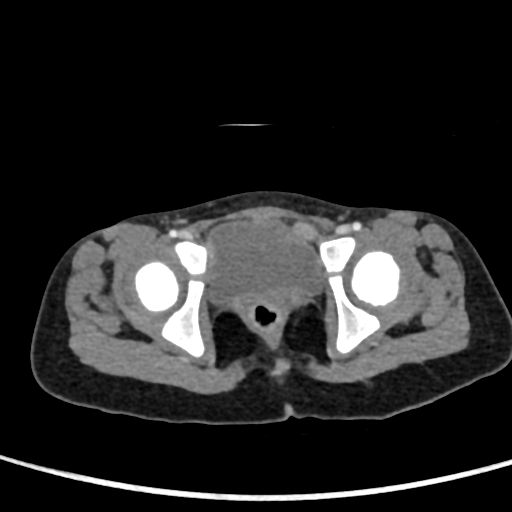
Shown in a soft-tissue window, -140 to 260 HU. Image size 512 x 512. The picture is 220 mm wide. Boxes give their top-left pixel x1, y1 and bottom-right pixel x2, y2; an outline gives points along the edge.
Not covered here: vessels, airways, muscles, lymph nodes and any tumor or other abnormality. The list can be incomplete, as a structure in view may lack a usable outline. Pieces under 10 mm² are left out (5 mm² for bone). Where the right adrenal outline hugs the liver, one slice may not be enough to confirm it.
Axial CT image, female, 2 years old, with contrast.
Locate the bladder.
Outline [269, 220, 282, 221, 296, 237, 316, 251, 322, 267, 321, 292, 310, 296, 271, 292, 230, 299, 221, 305, 212, 304, 209, 288, 218, 265, 218, 255, 210, 236, 212, 229, 227, 222].
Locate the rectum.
Outline [258, 301, 271, 302, 276, 304, 281, 309, 282, 323, 280, 328, 275, 333, 262, 333, 255, 329, 250, 323, 248, 311, 250, 307, 255, 302].
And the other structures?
Upper right femur: outline [151, 262, 164, 264, 172, 272, 178, 287, 178, 296, 175, 303, 171, 307, 160, 311, 152, 311, 147, 308, 140, 300, 135, 286, 135, 277, 137, 272, 141, 267]
Large bowel: x1=266 y1=294 x2=302 y2=313
Small bowel: x1=292 y1=221 x2=317 y2=240
Upper left femur: outline [375, 250, 386, 252, 392, 256, 397, 263, 400, 273, 399, 292, 394, 300, 385, 306, 374, 306, 360, 300, 350, 286, 353, 268, 356, 263, 364, 254]
Remaining bones: outline [191, 280, 200, 281, 203, 284, 198, 306, 198, 327, 203, 344, 203, 352, 199, 356, 192, 355, 162, 335, 163, 327, 169, 318, 185, 303, 188, 294, 188, 285]; outline [186, 241, 202, 246, 206, 250, 205, 269, 203, 272, 198, 274, 192, 274, 180, 261, 180, 258, 175, 250, 175, 247, 177, 244]; outline [340, 238, 352, 238, 355, 243, 353, 251, 341, 270, 328, 271, 321, 258, 320, 245, 323, 242, 336, 240]; outline [334, 276, 341, 277, 343, 290, 349, 302, 353, 306, 374, 316, 379, 322, 379, 327, 377, 329, 346, 352, 341, 352, 336, 346, 338, 338, 338, 310, 336, 299, 329, 281, 329, 279]
Body surface (skin): outline [250, 191, 294, 192, 347, 205, 417, 210, 450, 222, 473, 245, 498, 290, 510, 304, 510, 366, 433, 403, 384, 419, 301, 419, 260, 426, 167, 423, 117, 415, 68, 403, 40, 385, 31, 364, 34, 325, 50, 275, 73, 244, 96, 230, 132, 216]